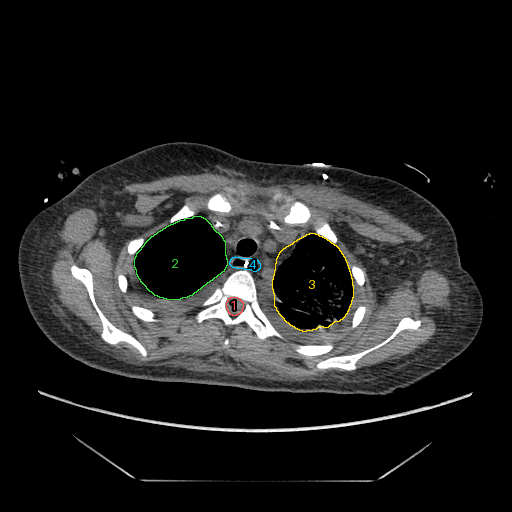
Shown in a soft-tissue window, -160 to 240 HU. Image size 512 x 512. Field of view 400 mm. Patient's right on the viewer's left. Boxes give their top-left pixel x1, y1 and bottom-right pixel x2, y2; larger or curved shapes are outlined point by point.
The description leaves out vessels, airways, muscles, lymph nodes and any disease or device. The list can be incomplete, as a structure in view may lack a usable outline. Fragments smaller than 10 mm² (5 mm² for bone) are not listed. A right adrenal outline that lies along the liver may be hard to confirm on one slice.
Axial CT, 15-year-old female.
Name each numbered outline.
1: spinal canal
2: right lung
3: left lung
4: esophagus
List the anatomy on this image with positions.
- Spinal canal: x1=226 y1=297 x2=243 y2=315
- Right lung: outline [193, 216, 205, 218, 222, 236, 227, 265, 224, 271, 192, 295, 180, 299, 154, 295, 136, 274, 136, 253, 158, 231]
- Left lung: outline [309, 233, 318, 234, 339, 248, 351, 274, 353, 297, 342, 319, 328, 327, 302, 331, 286, 322, 276, 310, 272, 279, 279, 252]
- Esophagus: x1=229 y1=256 x2=260 y2=271
- Bones: outline [74, 266, 80, 269, 87, 270, 90, 273, 92, 278, 94, 304, 84, 283, 72, 274, 72, 268]; outline [98, 310, 115, 328, 136, 340, 143, 347, 145, 353, 143, 354, 136, 347, 126, 341, 110, 343, 105, 340, 102, 336, 103, 325]; x1=118 y1=276 x2=127 y2=291; x1=128 y1=240 x2=142 y2=253; x1=133 y1=307 x2=152 y2=321; x1=172 y1=207 x2=192 y2=220; outline [240, 271, 247, 272, 251, 277, 255, 289, 255, 301, 276, 334, 261, 338, 245, 320, 236, 323, 226, 323, 219, 317, 209, 317, 201, 320, 198, 318, 199, 314, 209, 307, 205, 303, 206, 301, 217, 290, 221, 290, 233, 274] with a hole [227, 295, 234, 295, 245, 299, 249, 301, 251, 305, 247, 306, 232, 320, 225, 309, 225, 297]; x1=208 y1=195 x2=229 y2=211; x1=285 y1=202 x2=309 y2=223; x1=299 y1=346 x2=330 y2=355; outline [324, 225, 327, 225, 335, 236, 334, 241, 318, 232, 319, 229]; outline [366, 351, 368, 351, 355, 362, 354, 367, 352, 369, 345, 369, 341, 367, 322, 368, 318, 365, 321, 362, 330, 358, 350, 356]; x1=352 y1=268 x2=363 y2=284; x1=353 y1=307 x2=365 y2=326; outline [404, 318, 409, 318, 414, 321, 417, 321, 419, 322, 419, 325, 415, 329, 406, 328, 400, 330, 389, 339, 396, 330, 399, 323]
- Skin surface: outline [176, 142, 203, 144, 256, 162, 329, 164, 386, 178, 416, 192, 448, 221, 461, 264, 479, 291, 482, 314, 473, 339, 438, 370, 405, 387, 380, 395, 261, 391, 205, 383, 138, 379, 97, 369, 68, 355, 45, 335, 26, 302, 18, 254, 27, 226, 44, 208, 68, 193, 81, 177, 148, 148]